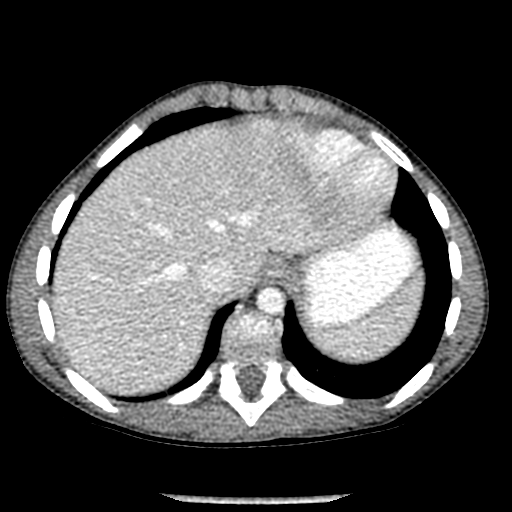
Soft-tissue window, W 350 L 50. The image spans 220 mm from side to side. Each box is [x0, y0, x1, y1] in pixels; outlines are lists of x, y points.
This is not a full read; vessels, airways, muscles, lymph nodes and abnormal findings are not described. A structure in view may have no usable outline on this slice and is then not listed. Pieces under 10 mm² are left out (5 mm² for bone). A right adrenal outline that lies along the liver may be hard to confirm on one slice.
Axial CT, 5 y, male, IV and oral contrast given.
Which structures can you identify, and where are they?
Spinal canal: [236, 365, 265, 392]
Right lung: outline 196,108 220,108 226,110 228,113 223,117 198,123 170,133 132,151 120,160 88,194 84,197 82,196 93,178 107,164 139,138 151,125 171,114; outline 229,305 232,307 232,309 221,325 219,334 219,344 214,358 206,366 198,379 189,385 182,386 181,384 194,370 202,356 206,345 208,333 215,316 221,309; 5.4 cm²
Left lung: outline 401,170 409,175 426,199 447,248 450,295 443,329 430,358 396,389 375,397 340,395 306,378 287,357 282,344 286,308 291,306 305,339 319,354 346,366 378,362 409,338 424,305 427,272 417,236 393,215 392,205; 18.2 cm²
Heart: outline 309,120 328,120 346,128 380,151 397,169 395,187 385,210 367,224 342,235 330,236 323,232 308,184 288,151 286,134 291,123; 16.0 cm²
Esophagus: [263, 257, 295, 283]; 1.3 cm²
Liver: outline 272,116 281,118 285,123 285,150 306,188 319,226 317,247 302,253 272,250 263,261 253,286 212,311 197,358 192,367 172,384 135,396 100,390 86,380 72,363 53,316 52,284 56,260 76,214 95,189 136,152 184,132; 87.4 cm²
Spleen: outline 420,268 424,271 424,285 417,315 406,337 391,351 372,361 349,363 323,353 311,341 311,333 345,328 381,307 395,296; 8.4 cm²
Stomach: outline 381,220 391,222 411,239 419,256 415,270 391,296 362,316 332,329 313,328 303,307 303,262 346,244; 15.4 cm²
Bones: [36, 247, 50, 284]; [38, 300, 54, 340]; [52, 195, 73, 233]; outline 70,370 77,373 93,386 116,409 116,411 106,411 78,391 71,383 68,377 67,372; outline 133,124 141,130 141,133 109,161 103,165 99,165 98,161 104,152; [170, 371, 211, 403]; outline 231,362 233,362 231,368 235,372 234,377 240,389 238,396 246,403 255,403 263,397 261,389 266,378 265,371 269,367 268,363 275,362 281,366 279,381 284,390 261,413 253,425 247,424 238,411 222,397 219,390 222,377 220,370 222,366; outline 292,367 305,380 340,398 341,401 339,403 330,405 321,404 306,399 295,390 288,381 287,375; outline 373,132 381,135 400,150 409,160 412,168 408,170 394,161 377,144 372,137; outline 429,364 431,365 432,369 427,380 410,396 408,396 399,403 388,407 387,405 394,399 399,391 421,369; [428, 193, 449, 227]; [445, 298, 460, 334]; [448, 242, 462, 278]
Skin surface: outline 203,81 296,85 325,92 352,104 392,131 440,181 463,213 485,267 489,298 485,329 466,363 440,388 400,417 376,427 324,437 255,443 187,443 137,433 90,416 52,393 27,368 8,320 3,291 17,245 31,218 53,189 124,121 161,96